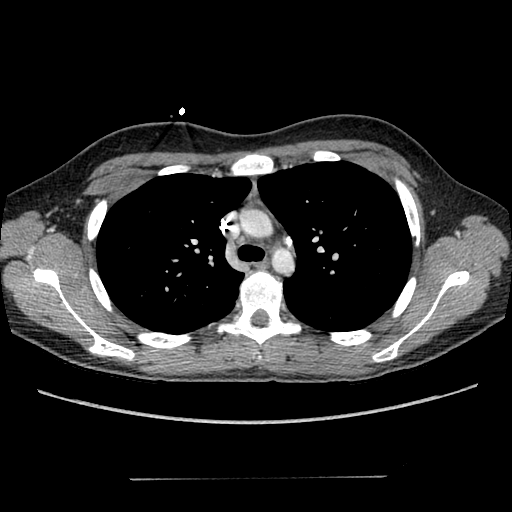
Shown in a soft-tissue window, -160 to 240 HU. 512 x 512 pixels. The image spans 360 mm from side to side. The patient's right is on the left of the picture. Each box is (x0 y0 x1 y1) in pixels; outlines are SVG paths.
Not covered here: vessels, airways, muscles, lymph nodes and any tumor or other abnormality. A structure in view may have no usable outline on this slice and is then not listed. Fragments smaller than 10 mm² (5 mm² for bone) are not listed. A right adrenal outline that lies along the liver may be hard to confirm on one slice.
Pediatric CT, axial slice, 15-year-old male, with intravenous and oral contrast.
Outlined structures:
- Right lung: outline M171 174L246 178L251 184L243 199L219 219L217 226L225 240V261L243 275L233 306L218 319L184 333L154 331L131 319L110 297L100 276L96 256L98 235L111 208L154 178Z with a hole M191 237L198 240V254L193 252L194 247L189 243Z with a hole M209 254L214 257L213 267L207 263Z
- Spinal canal: (252 309 268 327)
- Esophagus: (255 258 269 269)
- Left lung: outline M341 161L374 174L395 193L409 230L411 259L399 294L380 315L358 329L328 331L299 319L286 303L284 283L296 271L298 256L291 235L280 221V173L304 164Z with a hole M312 227L323 231L315 244L311 238L317 233Z with a hole M318 245L326 250L323 254L315 251Z with a hole M335 251L340 257L333 262L331 254Z
- Bones: outline M38 268L50 269L56 273L59 281V288L64 299L73 311L90 329L105 340L131 350L134 355L133 357L129 359L116 355H107L92 352L90 348L95 343L94 337L67 309L59 293L53 286L35 280L33 273Z; outline M102 201L106 205L105 215L103 217L97 233L93 237L89 238L87 231L88 221L95 207Z; outline M91 270H93L96 273L105 290L109 300L110 309H107L99 301L94 293L89 275Z; (140 333 188 348); (159 166 187 175); outline M259 271L265 272L280 283L279 320L282 323L288 321L293 325H299V330L289 334H274L261 343L242 333L233 334L223 329L219 331L218 329L221 325H226L239 319L242 314V283L252 274Z with a hole M262 309L270 316L271 325L269 327L254 328L250 324L251 316L257 310Z; (232 154 272 174); (314 151 339 160); (332 330 370 345); outline M457 271H466L469 274L467 281L464 284L450 286L441 295L431 315L414 332L399 344L397 348V353L394 357L380 361L375 360L373 358L375 354L389 347L408 334L427 315L438 297L442 286L448 276Z; outline M412 278L415 280V287L412 296L403 311L398 315L394 316L393 314L396 303L406 284Z; outline M397 181L404 185L414 201L419 221L420 237L418 243H416V236L413 235L410 230L406 213L396 186Z
- Skin surface: outline M333 114L370 116L398 127L417 141L448 174L493 199L507 212L511 239L510 295L502 316L490 328L435 361L415 369L395 371L369 381H330L311 385L170 383L95 373L54 357L14 332L1 295L0 272L1 216L13 192L54 170L103 136L136 124L181 119L233 134H258Z